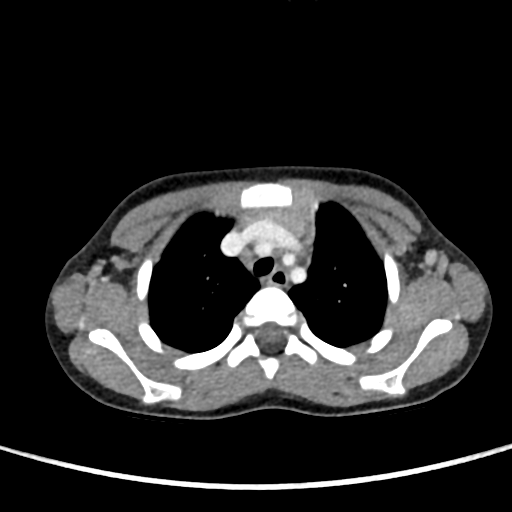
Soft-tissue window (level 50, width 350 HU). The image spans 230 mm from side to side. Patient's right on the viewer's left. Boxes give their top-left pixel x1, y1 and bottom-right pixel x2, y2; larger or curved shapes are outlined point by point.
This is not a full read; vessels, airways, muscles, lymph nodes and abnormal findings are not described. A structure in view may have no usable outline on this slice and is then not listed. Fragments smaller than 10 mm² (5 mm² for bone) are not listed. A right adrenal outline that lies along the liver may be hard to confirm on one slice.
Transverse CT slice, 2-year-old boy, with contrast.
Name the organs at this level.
Spinal canal, right lung, left lung, thymus and esophagus.
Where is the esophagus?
At x1=261 y1=268 x2=288 y2=286.
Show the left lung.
Outline [326, 204, 336, 204, 355, 221, 380, 262, 385, 277, 385, 306, 378, 328, 365, 339, 341, 346, 319, 337, 290, 296, 290, 291, 303, 284, 310, 275, 319, 213].
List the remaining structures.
Spinal canal: outline [269, 325, 278, 326, 282, 330, 284, 335, 283, 345, 277, 351, 267, 351, 260, 345, 259, 342, 259, 335, 261, 331, 263, 328]
Right lung: outline [199, 215, 229, 222, 219, 241, 219, 251, 226, 258, 234, 258, 252, 278, 253, 292, 233, 316, 228, 333, 219, 343, 203, 351, 188, 351, 166, 342, 155, 331, 150, 313, 150, 284, 154, 269, 169, 245, 184, 225]
Thymus: outline [283, 207, 295, 207, 301, 211, 304, 219, 304, 228, 300, 236, 292, 233, 276, 221, 268, 218, 259, 219, 243, 225, 240, 224, 240, 216, 246, 211, 262, 208]
Skeleton: outline [96, 329, 105, 329, 110, 332, 119, 342, 122, 349, 136, 369, 147, 379, 153, 382, 167, 384, 179, 388, 179, 397, 165, 397, 151, 402, 145, 401, 144, 396, 146, 393, 144, 387, 132, 369, 115, 352, 107, 347, 93, 342, 89, 338, 90, 332]; x1=137 y1=260 x2=151 y2=299; x1=139 y1=323 x2=161 y2=351; outline [235, 324, 240, 329, 241, 334, 234, 344, 220, 358, 206, 366, 197, 369, 185, 369, 176, 366, 175, 362, 180, 358, 192, 354, 206, 352, 221, 344, 232, 331]; outline [248, 335, 252, 336, 258, 349, 258, 355, 256, 356, 249, 354, 236, 365, 229, 365, 228, 357, 230, 353, 240, 345]; outline [264, 184, 276, 184, 289, 188, 291, 192, 291, 203, 288, 205, 243, 206, 241, 202, 243, 191, 253, 186]; outline [268, 287, 274, 287, 281, 290, 290, 300, 294, 310, 288, 315, 295, 315, 295, 322, 293, 324, 282, 325, 273, 320, 264, 321, 258, 325, 246, 324, 244, 319, 251, 316, 246, 312, 247, 305, 258, 292]; x1=260 y1=358 x2=277 y2=378; x1=285 y1=335 x2=316 y2=363; outline [304, 323, 315, 337, 326, 344, 336, 348, 340, 348, 350, 353, 354, 357, 354, 360, 350, 364, 341, 364, 323, 356, 302, 337, 300, 331]; outline [435, 319, 448, 320, 452, 325, 446, 332, 434, 336, 408, 365, 401, 378, 401, 385, 404, 389, 402, 393, 390, 393, 382, 389, 362, 387, 360, 383, 361, 378, 365, 376, 381, 375, 399, 367, 413, 353, 423, 331]; x1=368 y1=330 x2=391 y2=352; x1=385 y1=255 x2=399 y2=302
Outer skin contour: outline [272, 165, 337, 166, 378, 174, 407, 192, 434, 224, 466, 254, 485, 280, 491, 299, 489, 330, 467, 373, 447, 391, 418, 407, 347, 417, 268, 410, 224, 419, 155, 419, 107, 406, 78, 387, 58, 362, 45, 326, 51, 288, 70, 258, 124, 198, 152, 180, 186, 171]